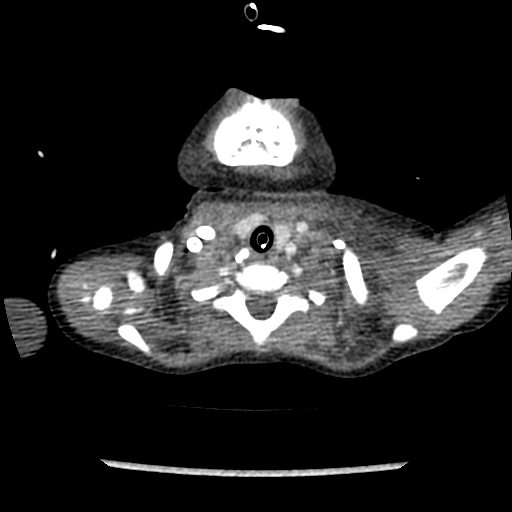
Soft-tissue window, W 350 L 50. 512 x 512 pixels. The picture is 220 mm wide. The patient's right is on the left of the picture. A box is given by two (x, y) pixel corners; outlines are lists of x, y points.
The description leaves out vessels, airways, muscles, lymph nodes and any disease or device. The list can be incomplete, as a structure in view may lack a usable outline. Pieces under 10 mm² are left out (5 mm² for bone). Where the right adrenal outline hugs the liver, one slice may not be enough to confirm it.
Pediatric CT, axial slice, boy aged 2, with intravenous and oral contrast.
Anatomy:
- Vertebral canal: (245, 293)-(277, 319)
- Esophagus: (234, 245)-(250, 264)
- Bone: (94, 287)-(111, 309); (118, 325)-(148, 350); (128, 272)-(143, 291); (154, 243)-(172, 274); (192, 286)-(217, 301); outline (255, 98) (262, 104) (267, 102) (289, 123) (296, 148) (290, 161) (284, 165) (228, 165) (218, 158) (214, 139) (220, 124) (246, 103) (251, 104); outline (237, 290) (244, 295) (244, 303) (247, 311) (256, 320) (268, 319) (275, 311) (278, 298) (282, 295) (298, 297) (305, 300) (308, 305) (305, 310) (298, 309) (290, 313) (259, 343) (254, 339) (251, 332) (230, 313) (225, 309) (214, 305) (216, 300) (231, 296); (237, 264)-(287, 290); (310, 291)-(324, 304); outline (347, 251) (353, 254) (359, 263) (362, 280) (366, 290) (365, 299) (361, 303) (353, 295) (346, 279) (343, 259); (394, 325)-(416, 340); outline (475, 248) (479, 248) (485, 256) (479, 270) (473, 279) (437, 313) (422, 300) (416, 282) (459, 253)
- Body surface (skin): outline (236, 90) (259, 96) (292, 98) (310, 110) (328, 139) (337, 181) (353, 196) (437, 227) (455, 222) (490, 204) (499, 204) (510, 210) (511, 272) (507, 297) (510, 301) (484, 325) (361, 377) (334, 377) (284, 363) (229, 365) (174, 375) (89, 351) (58, 335) (36, 349) (22, 348) (10, 325) (9, 306) (16, 300) (39, 297) (58, 267) (69, 258) (97, 246) (146, 234) (175, 218) (186, 202) (186, 188) (178, 169) (178, 156) (184, 139) (213, 102)